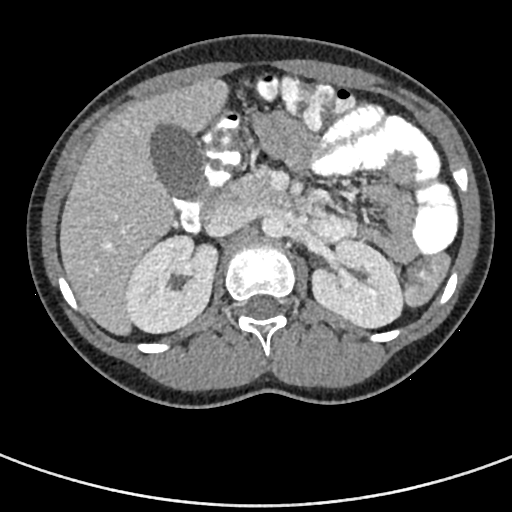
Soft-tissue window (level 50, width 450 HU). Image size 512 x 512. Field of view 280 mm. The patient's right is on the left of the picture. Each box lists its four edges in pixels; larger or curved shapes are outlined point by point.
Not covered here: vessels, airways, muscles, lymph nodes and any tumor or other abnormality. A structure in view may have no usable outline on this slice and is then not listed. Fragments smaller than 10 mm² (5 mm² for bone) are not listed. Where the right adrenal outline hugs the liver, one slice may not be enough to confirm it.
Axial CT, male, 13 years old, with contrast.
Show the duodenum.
Outline (225, 186) (229, 186) (233, 191) (245, 196) (259, 197) (268, 194) (272, 190) (276, 190) (306, 198) (310, 202) (309, 212) (304, 219) (301, 219) (286, 209) (271, 205) (247, 206) (242, 204) (229, 204) (224, 206) (212, 219) (209, 219) (205, 212) (206, 205) (211, 196).
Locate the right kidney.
Outline (174, 235) (188, 235) (195, 247) (209, 245) (217, 250) (209, 299) (204, 309) (185, 325) (166, 333) (149, 333) (137, 327) (126, 311) (127, 283) (140, 260) (157, 244).
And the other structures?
Liver: outline (212, 78) (224, 82) (228, 95) (216, 114) (199, 131) (194, 132) (173, 118) (160, 119) (147, 131) (149, 165) (157, 183) (171, 199) (174, 216) (169, 229) (139, 256) (125, 279) (123, 309) (131, 327) (129, 334) (112, 333) (85, 309) (66, 274) (60, 246) (60, 224) (67, 196) (92, 142) (113, 117) (148, 98)
Gallbladder: outline (161, 121) (173, 121) (181, 124) (192, 133) (201, 147) (204, 175) (198, 189) (190, 195) (177, 196) (167, 191) (159, 182) (153, 169) (148, 149) (148, 137) (151, 129)
Large intestine: outline (224, 109) (235, 109) (241, 114) (238, 130) (245, 145) (247, 163) (239, 173) (217, 187) (207, 197) (202, 209) (203, 230) (199, 234) (175, 231) (173, 224) (176, 207) (172, 197) (189, 198) (201, 188) (206, 178) (206, 158) (200, 142) (200, 134); outline (257, 70) (294, 74) (343, 86) (354, 93) (357, 103) (324, 130) (315, 132) (290, 114) (280, 99) (267, 102) (244, 84) (244, 77); left=402, top=252, right=452, bottom=307
Pancreas: left=232, top=173, right=269, bottom=195
Spinal canal: left=245, top=294, right=278, bottom=319
Small intestine: outline (365, 102) (379, 104) (387, 114) (405, 118) (425, 134) (440, 157) (442, 175) (457, 205) (458, 229) (450, 244) (436, 253) (417, 255) (402, 266) (368, 241) (345, 237) (327, 243) (306, 229) (314, 199) (320, 200) (331, 214) (381, 227) (384, 224) (381, 214) (363, 193) (372, 175) (370, 172) (302, 175) (266, 154) (250, 125) (257, 111) (280, 109) (308, 131) (322, 135) (345, 113)
Left kidney: outline (349, 239) (362, 242) (379, 252) (393, 269) (402, 294) (402, 310) (398, 317) (385, 325) (371, 328) (354, 325) (319, 303) (313, 296) (313, 272) (319, 268) (337, 272) (339, 257) (335, 246)
Bones: left=59, top=278, right=76, bottom=307; left=138, top=344, right=167, bottom=353; outline (265, 246) (283, 254) (289, 262) (294, 277) (291, 290) (279, 297) (269, 293) (255, 293) (243, 300) (235, 299) (226, 285) (231, 260) (245, 248) (247, 250); outline (278, 315) (282, 315) (286, 319) (286, 323) (284, 326) (274, 331) (270, 336) (269, 353) (267, 355) (264, 351) (260, 339) (253, 332) (243, 330) (239, 326) (239, 319) (241, 316) (245, 316) (251, 317) (255, 320) (266, 320); left=371, top=330, right=399, bottom=341; left=440, top=273, right=457, bottom=303; left=453, top=168, right=467, bottom=190
Skin surface: outline (234, 34) (282, 34) (335, 42) (398, 68) (449, 107) (467, 131) (485, 167) (493, 197) (495, 233) (491, 260) (481, 290) (457, 328) (418, 369) (396, 385) (370, 397) (329, 404) (266, 394) (203, 409) (155, 403) (119, 387) (91, 367) (58, 330) (36, 290) (26, 245) (28, 206) (42, 165) (66, 127) (95, 96) (141, 64) (187, 44)